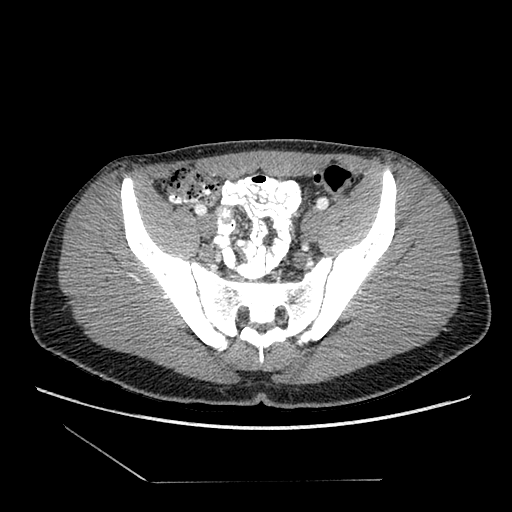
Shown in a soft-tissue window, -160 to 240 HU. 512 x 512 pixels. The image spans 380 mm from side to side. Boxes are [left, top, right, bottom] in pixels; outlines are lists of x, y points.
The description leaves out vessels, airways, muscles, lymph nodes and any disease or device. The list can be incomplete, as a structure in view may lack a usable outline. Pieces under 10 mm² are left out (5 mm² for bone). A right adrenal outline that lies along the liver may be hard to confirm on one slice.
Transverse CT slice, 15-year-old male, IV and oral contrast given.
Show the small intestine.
Outline 250,175 289,180 301,189 289,249 271,271 256,279 242,277 228,269 214,240 224,184.
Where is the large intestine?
At [160, 166, 221, 206]; [314, 163, 357, 198].
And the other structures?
Bones: outline 386,171 393,177 396,188 395,226 386,250 321,337 301,340 302,335 311,329 313,323 310,322 294,335 264,347 261,360 260,348 242,339 240,334 246,327 260,335 274,328 284,330 289,320 284,305 277,306 273,318 262,323 251,319 247,306 239,306 234,319 235,334 225,336 227,343 222,349 209,345 201,340 171,300 164,296 161,286 131,250 126,239 121,190 122,183 128,178 133,183 142,223 152,241 165,253 194,262 208,273 231,283 296,284 308,274 314,275 323,258 333,260 366,236 379,207
Skin surface: outline 275,138 319,140 391,150 416,162 434,176 463,212 479,256 491,309 489,326 483,337 428,376 395,393 348,407 316,409 158,401 99,379 41,346 32,332 30,302 42,252 63,209 98,171 125,156 155,154 214,142